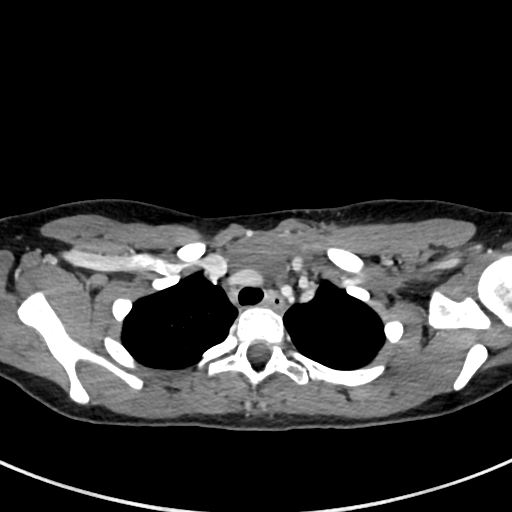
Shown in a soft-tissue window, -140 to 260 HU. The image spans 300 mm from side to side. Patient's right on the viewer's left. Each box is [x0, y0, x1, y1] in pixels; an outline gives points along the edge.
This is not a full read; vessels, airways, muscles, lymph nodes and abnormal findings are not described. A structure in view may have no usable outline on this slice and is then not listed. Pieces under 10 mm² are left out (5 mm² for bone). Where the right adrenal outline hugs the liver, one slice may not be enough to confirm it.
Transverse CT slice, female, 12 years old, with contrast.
On this slice:
The right lung is at outline 195,273 220,287 237,311 225,338 205,350 196,362 183,367 153,367 140,362 122,341 124,320 135,302 174,286. Thymus: [227, 236, 288, 285]. Spinal canal: [247, 344, 271, 365]. Esophagus: [263, 289, 285, 312]. Left lung at outline 322,282 330,283 365,304 381,322 383,342 374,356 363,365 351,369 330,367 302,353 292,341 284,324 284,315 292,306 312,300. Bones: outline 38,292 43,295 65,332 73,341 124,372 135,376 141,381 141,387 134,388 106,367 88,359 79,358 74,364 75,374 86,392 88,400 81,402 73,399 70,395 70,379 65,368 54,357 43,336 34,327 24,323 18,315 20,306 31,295; outline 107,337 116,341 125,349 132,359 133,367 122,365 111,356 106,349 104,342; [112, 299, 131, 320]; [152, 277, 178, 289]; [177, 242, 205, 263]; outline 251,308 266,308 278,315 283,332 281,340 276,343 254,339 248,345 246,358 256,373 265,369 274,346 280,348 287,360 302,368 305,365 293,355 294,353 337,371 354,371 376,366 382,366 383,369 368,382 354,386 312,378 307,368 305,372 308,379 304,384 277,370 256,383 237,370 210,374 208,369 211,363 236,353 241,343 237,327 231,332 237,340 231,349 200,365 204,353 222,343 230,334 231,328 238,324 241,314; [328, 248, 362, 272]; [346, 286, 369, 301]; [385, 321, 402, 342]; [429, 292, 490, 329]; outline 476,344 481,344 486,349 487,356 466,383 460,388 455,389 454,383 462,370 467,354 470,349; [478, 256, 511, 326]. Skin surface: outline 103,198 147,202 202,216 325,208 386,198 440,200 486,210 508,211 511,214 510,387 446,415 355,429 234,431 204,427 132,427 93,424 66,417 1,379 0,220 1,217 59,204.